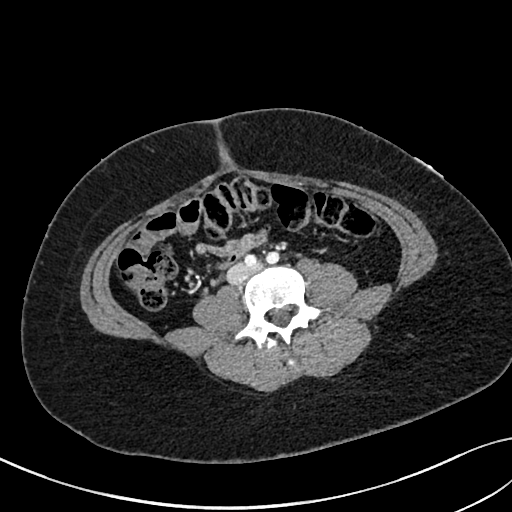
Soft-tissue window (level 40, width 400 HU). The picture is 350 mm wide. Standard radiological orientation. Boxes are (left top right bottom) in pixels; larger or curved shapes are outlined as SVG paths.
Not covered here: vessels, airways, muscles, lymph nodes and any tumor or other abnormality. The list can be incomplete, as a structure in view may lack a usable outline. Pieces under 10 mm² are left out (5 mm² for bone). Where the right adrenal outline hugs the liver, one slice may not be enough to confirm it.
Transverse CT slice, 10 y, girl, with contrast.
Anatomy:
[{"structure": "large intestine", "location": ["outline M161 242L171 244L173 258L179 269L176 276L167 284L168 300L166 305L159 311H150L142 307L136 295L122 280L116 266V257L124 247L130 246L146 254Z", "outline M241 174L261 186L282 183L341 196L377 217V228L371 235L361 237L312 221L294 233L280 223L276 203L273 202L262 211L233 212L227 237L213 240L203 229L202 196L218 182L229 183Z"]},
{"structure": "small intestine", "location": ["outline M195 196L199 200L200 215L197 227L191 235H183L177 232L171 233L164 238L157 240L144 252L135 245L128 244L127 242L132 234L149 219L163 212L176 210L181 204Z", "outline M266 222L270 224V230L265 243L260 247L248 251L238 261L225 268L217 269L215 267L217 262L223 260L222 257L209 253H198L195 250V245L198 242L221 246L231 239L241 237L247 232L258 230Z"]},
{"structure": "skeleton", "location": ["outline M272 267L294 270L301 277L304 285V303L319 312L314 318L307 321L306 327H295L291 331L288 343L278 332L269 331L259 347L249 335L238 338L236 336L250 321L251 315L244 297L247 283L255 275Z with a hole M287 303H295L300 308L285 328L275 326L263 318V314L268 309L281 307Z", "(268 338 275 347)"]},
{"structure": "outer skin contour", "location": ["outline M264 108L311 110L360 126L432 167L481 213L510 251V368L477 393L415 421L290 457L249 463H187L142 454L119 455L101 449L44 408L24 367L20 338L22 308L44 235L58 208L78 181L124 144L169 126Z"]}]